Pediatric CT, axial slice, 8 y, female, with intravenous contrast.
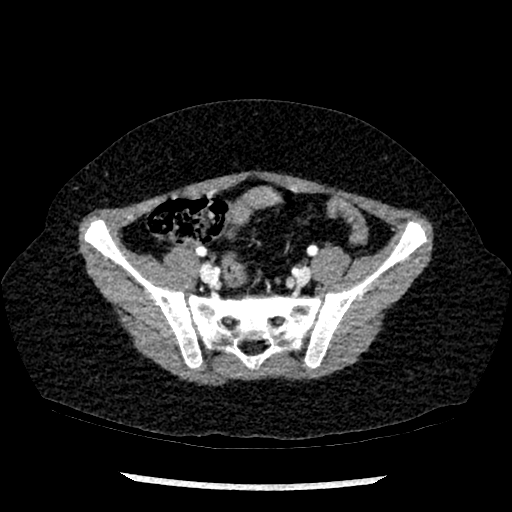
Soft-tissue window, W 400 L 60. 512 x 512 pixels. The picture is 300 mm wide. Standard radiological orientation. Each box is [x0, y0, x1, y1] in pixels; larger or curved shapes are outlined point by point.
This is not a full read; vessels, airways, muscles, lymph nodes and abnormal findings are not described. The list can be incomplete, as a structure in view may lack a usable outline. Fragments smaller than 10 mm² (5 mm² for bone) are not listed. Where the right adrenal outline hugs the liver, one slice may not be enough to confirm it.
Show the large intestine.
Outline 262,183 289,194 291,199 286,205 272,205 261,209 234,241 226,241 220,235 206,245 181,245 157,237 146,229 146,215 166,198 215,196 232,201 240,191; [220, 249, 249, 288]; outline 334,194 350,201 365,216 369,227 369,241 364,247 349,246 348,241 351,233 351,228 341,216 337,215 332,218 329,218 327,216 326,203 328,199; 26.1 cm².
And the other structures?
- Bones: outline 96,220 103,221 118,250 144,279 156,287 182,292 187,308 190,307 188,299 191,295 210,298 214,293 221,300 240,301 246,298 290,298 296,293 296,298 318,298 319,311 326,294 347,291 374,273 391,255 408,223 419,224 426,240 384,270 366,286 360,297 355,297 317,366 310,367 305,361 314,322 300,339 299,347 291,346 295,339 285,338 284,330 276,334 271,332 274,344 282,349 252,368 226,347 232,347 238,338 236,347 244,355 252,357 262,354 272,345 261,335 261,330 243,333 238,328 240,320 225,315 217,324 230,334 220,333 210,342 210,347 191,320 201,363 190,367 171,326 147,289 124,267 85,240 85,233 with a hole 274,315 281,315 287,320 279,328 271,330 267,318
- Skin surface: outline 248,98 330,108 377,128 418,159 455,196 485,245 510,269 510,298 497,338 481,375 462,401 381,429 285,441 220,435 172,437 149,433 69,409 47,398 37,387 14,338 1,297 1,277 39,233 58,192 112,143 149,120 190,106